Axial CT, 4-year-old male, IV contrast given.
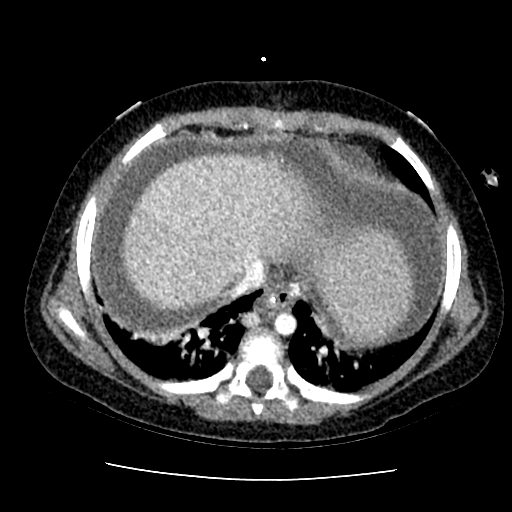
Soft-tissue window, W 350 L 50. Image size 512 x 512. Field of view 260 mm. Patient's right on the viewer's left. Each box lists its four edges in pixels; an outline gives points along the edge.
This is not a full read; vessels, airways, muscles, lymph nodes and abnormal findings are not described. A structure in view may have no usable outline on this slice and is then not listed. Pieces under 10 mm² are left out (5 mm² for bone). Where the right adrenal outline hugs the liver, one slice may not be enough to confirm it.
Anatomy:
Right lung: left=108, top=321, right=124, bottom=339; outline (126, 341) (139, 341) (149, 348) (155, 350) (160, 348) (165, 350) (168, 347) (173, 347) (178, 350) (179, 354) (176, 360) (171, 364) (162, 365) (160, 362) (158, 362) (157, 370) (151, 371) (139, 365) (124, 352) (121, 345); left=197, top=361, right=213, bottom=374; outline (251, 295) (253, 296) (251, 304) (246, 309) (238, 311) (235, 316) (231, 316) (217, 328) (214, 328) (208, 324) (207, 322) (210, 317) (219, 311) (227, 313) (229, 310) (226, 309) (226, 307) (230, 306) (241, 298); outline (233, 326) (240, 326) (242, 331) (236, 347) (234, 350) (230, 351) (222, 347) (218, 342) (216, 342) (214, 340) (214, 337) (216, 337) (216, 340) (219, 343) (223, 342) (228, 335) (225, 330) (228, 327). Liver: outline (214, 153) (247, 153) (286, 160) (309, 179) (322, 210) (332, 221) (347, 227) (372, 222) (393, 231) (407, 252) (414, 279) (413, 305) (401, 328) (381, 344) (367, 348) (352, 346) (332, 323) (305, 275) (294, 265) (269, 259) (250, 263) (224, 292) (199, 307) (167, 311) (141, 300) (128, 285) (120, 259) (121, 241) (130, 210) (142, 188) (156, 173) (180, 160). Spinal canal at left=250, top=370, right=269, bottom=391. Esophagus: outline (275, 282) (284, 282) (289, 284) (295, 291) (296, 297) (293, 303) (287, 309) (279, 312) (270, 323) (265, 323) (252, 308) (252, 306) (264, 291). Left lung: outline (389, 149) (403, 157) (415, 171) (415, 173) (419, 177) (424, 186) (426, 196) (424, 196) (419, 191) (414, 190) (396, 172) (388, 157) (387, 150); left=411, top=334, right=421, bottom=344. Bones: left=60, top=309, right=83, bottom=336; outline (92, 198) (94, 198) (96, 214) (90, 245) (89, 278) (87, 281) (85, 291) (81, 284) (77, 269) (76, 239) (81, 217) (86, 206); outline (157, 124) (159, 124) (162, 127) (162, 130) (165, 134) (162, 137) (154, 140) (145, 146) (133, 157) (124, 162) (123, 160) (130, 148); outline (229, 363) (232, 366) (231, 374) (227, 378) (220, 380) (217, 386) (211, 391) (195, 393) (175, 393) (170, 392) (162, 387) (163, 384) (167, 383) (197, 381) (211, 377) (221, 371); left=218, top=394, right=228, bottom=402; outline (261, 336) (264, 338) (269, 337) (277, 346) (279, 354) (276, 356) (276, 363) (280, 366) (283, 372) (283, 382) (287, 389) (284, 397) (290, 401) (294, 400) (296, 404) (292, 409) (290, 409) (284, 399) (278, 397) (267, 398) (265, 396) (267, 391) (273, 385) (273, 373) (261, 363) (253, 366) (245, 376) (244, 382) (250, 391) (250, 395) (231, 394) (229, 385) (236, 376) (238, 366) (245, 360) (244, 354) (246, 352) (243, 349) (244, 346) (250, 339) (252, 340) (255, 337) (258, 338); left=252, top=404, right=262, bottom=414; outline (290, 367) (292, 367) (302, 379) (316, 387) (341, 394) (353, 395) (360, 398) (356, 401) (349, 403) (330, 403) (317, 400) (315, 401) (305, 397) (302, 395) (300, 388) (294, 383) (292, 383) (288, 378) (288, 369); outline (398, 138) (409, 148) (422, 163) (429, 175) (433, 187) (432, 188) (425, 183) (412, 164) (392, 146); outline (450, 226) (455, 231) (457, 236) (460, 247) (461, 259) (458, 286) (450, 306) (446, 308) (443, 304) (443, 301) (447, 266) (447, 234). Skin surface at outline (255, 80) (321, 80) (373, 94) (423, 121) (460, 166) (485, 218) (504, 295) (503, 316) (493, 349) (482, 370) (471, 381) (367, 433) (305, 443) (241, 443) (175, 433) (119, 415) (60, 383) (38, 360) (25, 327) (28, 280) (54, 205) (86, 149) (115, 118) (134, 104) (200, 82).